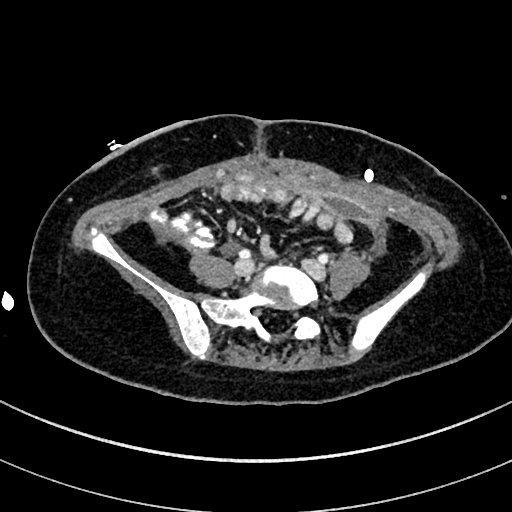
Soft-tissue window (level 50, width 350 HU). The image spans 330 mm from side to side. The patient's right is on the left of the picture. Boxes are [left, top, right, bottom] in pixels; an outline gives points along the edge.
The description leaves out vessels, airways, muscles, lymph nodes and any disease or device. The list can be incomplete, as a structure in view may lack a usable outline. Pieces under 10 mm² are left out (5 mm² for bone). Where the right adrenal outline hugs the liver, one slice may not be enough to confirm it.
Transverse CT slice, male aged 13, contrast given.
Outlined structures:
Small bowel: outline 154,208 161,208 166,213 169,220 185,211 191,212 192,218 194,220 199,219 204,226 210,228 210,231 215,240 214,246 212,248 197,247 188,243 181,236 169,232 162,224 154,221 150,217 149,213; outline 240,170 276,176 283,172 313,179 321,186 321,189 312,195 314,201 323,210 347,225 353,237 351,242 342,243 336,237 333,227 328,230 320,228 315,217 308,222 302,221 304,215 302,213 291,218 290,211 294,201 300,197 299,194 281,206 269,199 263,199 258,203 237,199 226,200 220,195 221,185 231,182; [260, 234, 277, 259]
Bone: outline 99,234 105,236 118,255 138,273 167,292 195,304 207,329 209,339 208,345 202,354 193,353 190,350 184,340 180,326 170,305 151,284 119,262 94,249 92,241; outline 255,292 273,302 253,305 249,309 249,312 257,318 261,326 268,333 268,339 260,336 253,326 247,328 244,325 232,326 229,324 219,323 210,316 207,309 202,306 204,301 207,303 214,300 238,300; outline 275,266 294,268 301,272 311,280 317,293 317,297 314,300 301,305 294,301 290,293 290,289 287,285 279,284 271,280 266,284 264,283 263,278 265,272 269,268; [295, 317, 319, 338]; outline 420,273 424,275 421,286 400,305 370,344 361,349 357,349 352,342 356,334 359,322 364,317 395,297
Body surface (skin): outline 218,114 238,114 264,120 313,120 350,126 399,144 424,158 472,196 510,240 510,327 475,352 451,364 320,404 225,405 188,401 121,383 63,355 37,327 26,289 30,251 45,212 74,179 111,150 118,150 169,123